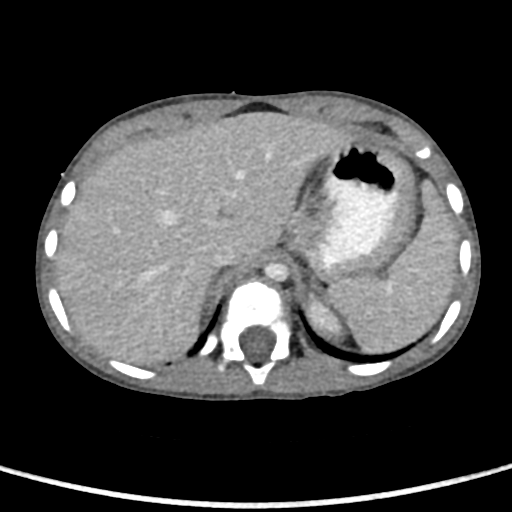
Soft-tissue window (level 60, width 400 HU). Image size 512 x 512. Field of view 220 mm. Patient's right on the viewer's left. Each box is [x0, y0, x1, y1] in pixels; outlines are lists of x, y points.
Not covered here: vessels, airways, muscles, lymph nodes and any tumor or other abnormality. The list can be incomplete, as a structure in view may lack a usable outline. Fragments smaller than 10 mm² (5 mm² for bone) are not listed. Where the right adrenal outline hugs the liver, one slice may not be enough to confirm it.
CT, axial slice, 2 y, male, with contrast.
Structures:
[{"structure": "spinal canal", "location": ["[241, 326, 273, 359]"]},
{"structure": "liver", "location": ["outline 248,113 285,114 320,122 349,132 351,141 312,165 303,179 285,227 266,253 239,261 230,245 215,250 212,261 218,270 203,293 196,337 182,354 161,365 140,365 97,351 73,326 57,276 62,233 82,184 97,166 127,146"]},
{"structure": "spleen", "location": ["outline 427,178 446,206 458,232 455,283 442,311 422,334 395,349 368,351 358,343 340,310 327,299 328,288 338,280 380,274 396,261 422,224 425,208 421,190 422,181"]},
{"structure": "stomach", "location": ["outline 357,141 384,146 410,162 417,182 417,209 407,242 384,270 326,282 312,269 304,255 323,228 327,200 324,182 328,163 333,155"]},
{"structure": "pancreas", "location": ["[286, 214, 321, 255]"]},
{"structure": "small intestine", "location": ["[307, 191, 325, 217]"]},
{"structure": "left adrenal gland", "location": ["[309, 274, 324, 294]"]},
{"structure": "left kidney", "location": ["outline 310,294 320,299 341,321 345,331 344,338 341,341 333,341 327,338 312,325 306,312 307,298"]},
{"structure": "skeleton", "location": ["[45, 230, 57, 256]", "[49, 289, 69, 329]", "[61, 182, 75, 205]", "[110, 361, 153, 378]", "[201, 336, 216, 354]", "outline 255,281 273,289 278,294 281,312 278,319 286,325 289,332 287,355 272,361 273,365 260,384 254,382 245,366 259,369 273,360 271,354 277,335 271,327 257,323 248,325 239,333 238,344 244,356 241,360 227,360 224,357 225,349 221,338 234,291 242,285", "[349, 362, 389, 375]", "outline 455,301 459,302 460,305 458,314 441,337 433,341 433,339 440,329 441,323 449,307", "[446, 184, 462, 213]", "[459, 241, 470, 273]"]},
{"structure": "outer skin contour", "location": ["outline 308,90 348,92 402,112 430,135 459,176 475,219 480,279 473,311 454,345 430,365 390,383 352,393 303,399 210,401 155,395 109,382 71,357 56,340 43,316 36,290 35,252 40,224 50,197 82,145 112,118 163,98 206,92 277,94"]}]